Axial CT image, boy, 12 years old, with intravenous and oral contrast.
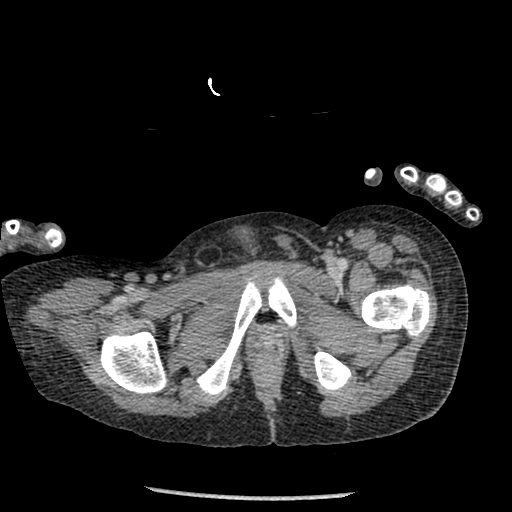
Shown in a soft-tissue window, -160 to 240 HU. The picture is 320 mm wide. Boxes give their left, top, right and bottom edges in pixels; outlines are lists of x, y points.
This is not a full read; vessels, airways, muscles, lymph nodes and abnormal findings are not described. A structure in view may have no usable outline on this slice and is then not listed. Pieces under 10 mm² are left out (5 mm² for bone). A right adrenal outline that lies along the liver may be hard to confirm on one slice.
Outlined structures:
- Rectum: outline (265, 349) (275, 352) (278, 355) (281, 363) (281, 369) (277, 382) (275, 385) (271, 387) (267, 387) (264, 385) (260, 380) (256, 370) (256, 357) (259, 352)
- Right proximal femur: outline (144, 331) (153, 336) (166, 383) (163, 388) (157, 391) (135, 392) (120, 385) (107, 373) (102, 365) (101, 350) (108, 337) (129, 336)
- Left proximal femur: outline (402, 286) (418, 288) (428, 296) (429, 313) (427, 323) (418, 334) (413, 335) (404, 327) (374, 327) (363, 320) (362, 305) (370, 293)
- Other bones: left=6, top=221, right=19, bottom=234; left=46, top=229, right=60, bottom=246; outline (250, 282) (259, 293) (261, 305) (241, 337) (228, 372) (225, 387) (219, 392) (211, 394) (202, 389) (197, 380) (220, 358) (228, 347) (234, 332) (235, 320) (242, 294); outline (277, 278) (286, 288) (293, 302) (296, 311) (296, 319) (293, 325) (287, 323) (269, 304) (269, 290) (275, 283) (275, 280); outline (319, 351) (328, 353) (350, 371) (349, 377) (345, 383) (340, 387) (336, 389) (328, 389) (320, 383) (314, 363) (314, 357); left=366, top=169, right=374, bottom=177; left=400, top=167, right=416, bottom=181; left=427, top=176, right=445, bottom=191; left=446, top=191, right=460, bottom=204; left=466, top=207, right=479, bottom=220
- Outer skin contour: outline (368, 204) (401, 206) (429, 219) (452, 246) (467, 292) (465, 339) (451, 390) (432, 415) (399, 433) (342, 445) (223, 448) (164, 443) (110, 427) (50, 400) (38, 389) (22, 359) (1, 297) (1, 280) (22, 262) (18, 255) (1, 256) (1, 225) (9, 220) (55, 225) (63, 235) (66, 250) (73, 254) (147, 262) (164, 256) (199, 228) (225, 218) (273, 211) (323, 222) (345, 210); outline (370, 166) (378, 166) (383, 171) (383, 179) (381, 183) (376, 187) (367, 186) (362, 181) (363, 172); outline (405, 165) (415, 166) (446, 178) (476, 207) (479, 213) (478, 220) (472, 225) (462, 225) (409, 193) (396, 177) (397, 170)